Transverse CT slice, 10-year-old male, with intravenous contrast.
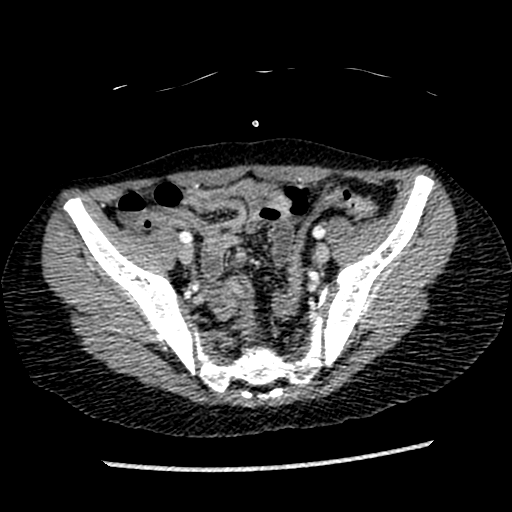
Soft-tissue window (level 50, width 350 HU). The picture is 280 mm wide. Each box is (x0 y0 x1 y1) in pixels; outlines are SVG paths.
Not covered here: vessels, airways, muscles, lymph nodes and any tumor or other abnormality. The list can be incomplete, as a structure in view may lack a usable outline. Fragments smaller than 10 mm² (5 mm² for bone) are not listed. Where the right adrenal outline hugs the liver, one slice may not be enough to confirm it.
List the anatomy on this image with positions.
[{"structure": "large intestine", "location": ["outline M125 187H139L144 191L156 218V226L150 233H140L126 226L120 219L115 206V198L117 194Z", "outline M236 276H244L248 278L256 295L254 312L255 339L252 342L242 341L234 330V299L230 287V282Z", "outline M336 181L350 184L362 194L372 195L380 205L379 214L353 222L343 210L331 208L308 227L302 258L303 279L299 316L291 323H282L271 312L272 289L286 278V263L299 223L310 210L322 187L328 182Z"]},
{"structure": "small intestine", "location": ["outline M248 176L302 184L310 191V206L295 228L280 269L272 260L270 230L266 223H262L245 243L226 252L223 276L231 295L233 313L229 320L221 321L210 309L202 290L201 234L189 228L159 225L151 187L156 182L167 180L188 188H219Z"]},
{"structure": "bones", "location": ["outline M76 198H79L88 215L122 256L139 268L160 275L168 281L191 336L194 373L164 339L157 338L158 332L151 328V323L139 304L135 300H129L133 296L94 258L64 208L67 201Z", "outline M196 338L198 340V344L201 349L200 350L207 357L206 360L218 367L232 366L236 363L237 360L243 356H246L250 353L254 354L257 350L265 349L279 358L285 364H291L294 368L288 369L283 376H278L264 383L255 384L249 382L246 379L237 378L232 375L229 377L225 389L221 392L217 391L205 383L200 375L203 362L198 358L197 349L198 347L196 345L198 342Z", "(244 392 249 396)", "(259 388 282 400)", "(288 372 311 383)", "outline M420 175L432 180L433 184L411 237L400 253L373 280L368 295L374 294L376 297L366 298L370 303L365 310H361L363 313L330 364L325 362V338L322 330L320 354L317 358L321 365L311 366L308 363L302 367L296 362L304 359L312 347V330L317 318L310 316H319L322 319L321 329L323 331L326 328L330 306L340 286L337 281L339 273L347 266L361 261L385 241L399 221L415 179Z", "(318 289 327 306)"]},
{"structure": "skin surface", "location": ["outline M267 138H299L382 159L424 158L441 166L479 202L510 247L511 257L510 299L495 338L479 358L461 376L441 389L366 418L327 427L211 439L169 437L94 419L36 383L22 359L1 298V266L19 233L45 198L70 180L117 172L183 148Z"]}]